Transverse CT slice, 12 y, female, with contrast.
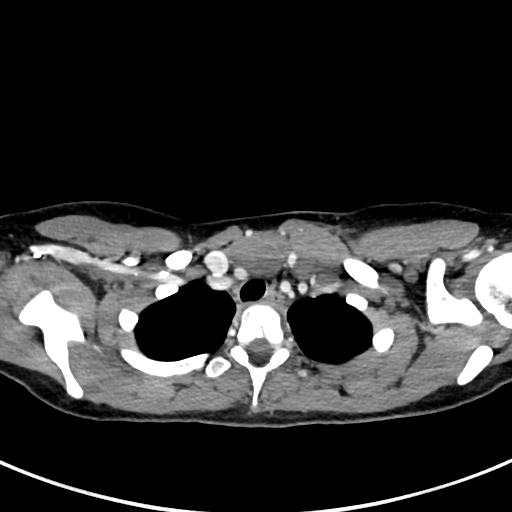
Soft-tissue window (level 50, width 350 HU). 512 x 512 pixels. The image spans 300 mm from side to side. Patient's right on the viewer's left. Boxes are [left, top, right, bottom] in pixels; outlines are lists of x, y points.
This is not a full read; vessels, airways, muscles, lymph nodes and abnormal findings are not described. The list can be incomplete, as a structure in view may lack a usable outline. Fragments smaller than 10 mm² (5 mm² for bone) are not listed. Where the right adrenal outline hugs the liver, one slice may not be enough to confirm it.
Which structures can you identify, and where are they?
[{"structure": "spinal canal", "location": ["outline 254,340 265,341 272,347 271,354 263,361 255,361 247,353 247,345"]},
{"structure": "right lung", "location": ["outline 193,281 200,281 212,290 225,292 232,300 235,311 223,341 212,351 180,359 150,357 141,349 136,338 135,329 140,315 152,304 175,294"]},
{"structure": "left lung", "location": ["outline 323,295 332,295 343,300 364,316 371,328 369,345 340,362 322,361 307,355 299,345 288,320 288,311 294,303"]},
{"structure": "thymus", "location": ["outline 244,239 255,239 273,246 282,258 283,266 281,270 273,276 263,276 244,267 232,264 227,255 227,249 232,244"]},
{"structure": "esophagus", "location": ["[264, 289, 284, 307]"]},
{"structure": "skeleton", "location": ["outline 44,290 51,294 56,305 77,317 83,335 82,341 69,340 66,343 69,369 82,390 79,397 75,397 68,392 62,371 47,354 42,329 37,325 25,324 19,318 25,306", "outline 123,309 132,311 137,316 137,321 129,331 123,329 119,322 119,315", "outline 124,349 137,352 150,360 158,362 177,362 201,354 205,354 206,357 202,365 198,368 194,368 185,373 173,374 169,376 158,376 146,373 130,364 122,355 122,350", "[155, 284, 177, 298]", "outline 181,250 190,252 191,258 189,262 179,269 169,267 166,263 166,259 174,252", "outline 217,358 222,358 227,361 230,365 220,374 215,376 209,376 206,373 206,368 214,359", "outline 235,346 240,346 243,349 248,357 248,363 255,368 262,368 267,365 278,348 284,348 289,353 283,362 265,373 265,376 257,393 255,404 253,403 254,386 252,377 250,375 250,371 247,367 238,362 231,354 231,350", "outline 255,305 268,306 278,315 279,326 283,334 283,338 278,344 272,343 265,336 255,337 248,342 243,343 238,339 237,336 242,323 242,315 248,308", "outline 349,258 358,260 375,271 377,274 377,287 370,287 364,285 348,273 345,268 344,261", "[346, 293, 367, 310]", "outline 386,328 389,328 392,331 393,339 389,347 386,350 380,352 374,346 373,337 380,330", "outline 436,259 440,259 444,263 442,281 446,291 456,299 468,299 481,315 481,321 479,323 474,325 467,325 455,321 434,323 430,320 426,295 427,278 430,266", "outline 483,345 491,349 491,359 469,381 462,384 458,383 458,376 465,367 471,355 478,347", "outline 506,253 510,253 511,258 510,327 500,323 497,318 481,304 475,291 476,280 483,267 494,258"]},
{"structure": "outer skin contour", "location": ["outline 87,200 136,204 197,222 296,210 346,211 375,204 413,201 439,201 493,212 510,212 510,384 464,405 437,413 340,425 270,428 97,421 59,411 0,372 0,217 1,214"]}]